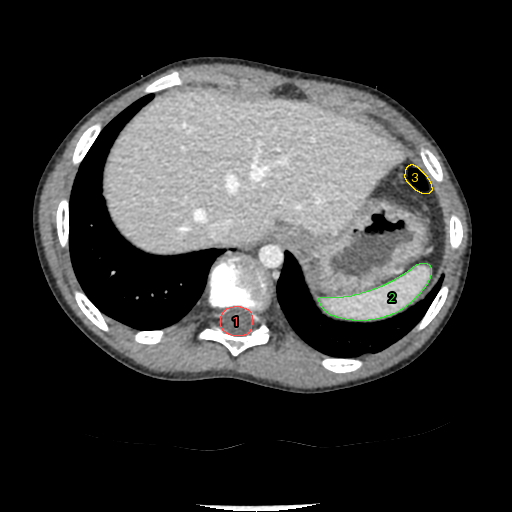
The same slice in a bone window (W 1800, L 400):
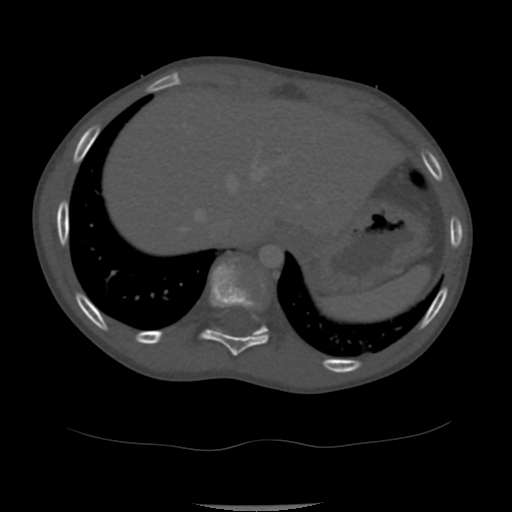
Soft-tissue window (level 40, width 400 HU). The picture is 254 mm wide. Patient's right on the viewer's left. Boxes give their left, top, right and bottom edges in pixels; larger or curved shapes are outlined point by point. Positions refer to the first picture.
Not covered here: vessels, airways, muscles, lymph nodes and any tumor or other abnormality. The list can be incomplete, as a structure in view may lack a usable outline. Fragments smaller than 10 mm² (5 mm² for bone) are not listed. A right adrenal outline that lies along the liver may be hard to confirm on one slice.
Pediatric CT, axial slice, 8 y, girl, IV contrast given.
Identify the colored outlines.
1: spinal canal
2: spleen
3: large intestine
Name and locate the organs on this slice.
Right lung at outline (144, 97) (149, 97) (149, 100) (118, 131) (101, 168) (101, 197) (109, 221) (130, 246) (150, 256) (216, 251) (197, 300) (176, 321) (158, 329) (133, 327) (97, 307) (82, 288) (70, 254) (70, 197) (80, 165) (112, 120). Liver: outline (188, 90) (218, 91) (246, 103) (292, 100) (311, 104) (382, 134) (407, 156) (381, 180) (344, 228) (334, 235) (321, 237) (297, 223) (278, 220) (252, 247) (214, 244) (176, 253) (152, 253) (134, 245) (114, 223) (104, 198) (104, 173) (114, 143) (131, 120) (161, 98). Spinal canal at left=220, top=306, right=252, bottom=335. The esophagus is at left=272, top=224, right=301, bottom=244. Left lung at outline (287, 253) (299, 266) (303, 283) (319, 314) (339, 324) (373, 324) (391, 320) (421, 302) (435, 288) (436, 293) (421, 318) (386, 347) (373, 352) (364, 351) (358, 355) (330, 355) (313, 347) (296, 332) (278, 300) (276, 287). Stomach at outline (375, 198) (409, 206) (425, 219) (430, 228) (427, 251) (396, 275) (371, 287) (335, 295) (320, 291) (312, 278) (305, 251) (307, 244) (312, 239) (327, 240) (341, 234) (366, 203). The spleen is at outline (419, 263) (427, 263) (431, 267) (431, 275) (427, 284) (409, 304) (390, 315) (368, 320) (345, 319) (330, 315) (318, 301) (319, 297) (350, 296) (376, 288). Large intestine: left=404, top=164, right=432, bottom=193. The skeleton is at left=56, top=200, right=68, bottom=245; outline (96, 125) (99, 126) (99, 131) (95, 139) (83, 157) (78, 162) (75, 163) (73, 161) (73, 153) (79, 139) (87, 129); outline (76, 293) (80, 293) (85, 296) (98, 310) (107, 326) (106, 330) (98, 327) (93, 323) (81, 310) (76, 301); left=135, top=331, right=162, bottom=344; left=146, top=72, right=180, bottom=91; outline (263, 325) (268, 330) (266, 332) (268, 335) (267, 341) (262, 344) (247, 347) (236, 355) (232, 354) (229, 349) (221, 342) (212, 339) (204, 339) (200, 337) (200, 334) (206, 329) (218, 329) (223, 333) (231, 336) (244, 337) (251, 335) (254, 331) (259, 329); left=210, top=260, right=255, bottom=307; left=322, top=358, right=360, bottom=372; outline (444, 287) (447, 288) (447, 295) (445, 301) (435, 316) (424, 327) (420, 328) (420, 324) (432, 302) (441, 289); left=421, top=150, right=442, bottom=181; left=449, top=216, right=462, bottom=247. The outer skin contour is at outline (197, 57) (251, 60) (369, 86) (404, 107) (433, 138) (465, 199) (471, 222) (471, 249) (465, 280) (450, 316) (432, 342) (412, 361) (371, 381) (322, 392) (286, 391) (229, 378) (161, 379) (140, 373) (110, 356) (85, 335) (61, 307) (42, 269) (33, 229) (34, 199) (48, 162) (74, 126) (101, 102) (164, 66).